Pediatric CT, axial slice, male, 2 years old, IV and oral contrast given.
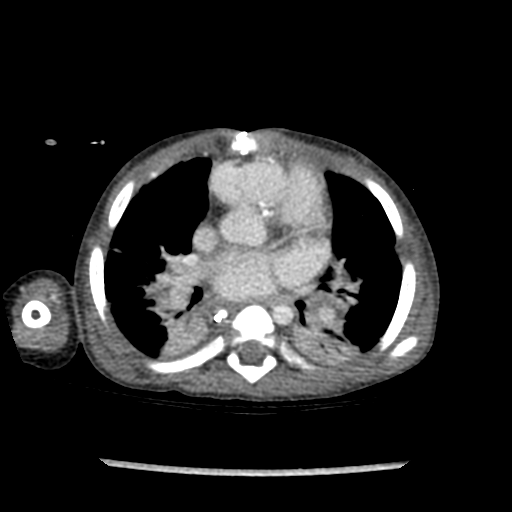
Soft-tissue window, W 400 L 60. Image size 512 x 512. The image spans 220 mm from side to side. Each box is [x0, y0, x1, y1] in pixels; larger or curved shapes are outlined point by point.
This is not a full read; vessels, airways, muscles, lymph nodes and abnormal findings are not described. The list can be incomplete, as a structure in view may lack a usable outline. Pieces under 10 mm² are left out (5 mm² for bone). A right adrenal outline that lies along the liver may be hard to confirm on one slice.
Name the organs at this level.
Right lung, heart, esophagus, spinal canal and left lung.
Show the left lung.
Outline 330,174 349,178 361,185 379,203 393,232 393,251 401,269 397,301 387,326 368,348 354,342 345,331 347,315 359,303 364,279 352,273 346,265 348,258 339,256 334,250 335,209 327,178.
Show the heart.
Outline 233,157 296,162 316,172 328,209 329,249 324,266 308,281 275,295 246,301 227,299 216,290 214,272 227,247 219,224 219,216 226,206 212,189 210,173 216,165.
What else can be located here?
Right lung: outline 195,158 204,158 210,165 205,180 207,208 191,233 189,250 171,253 163,243 158,243 157,258 162,262 162,268 145,275 144,280 135,285 142,290 142,310 158,318 155,326 164,333 155,353 150,354 137,347 118,325 112,312 114,302 106,295 104,271 110,252 124,253 113,244 113,239 132,200 145,186 174,166
Esophagus: [211, 306, 230, 323]
Spinal canal: [238, 341, 264, 363]
Bones: outline 32,300 40,301 49,310 50,319 41,327 29,327 24,323 22,319 22,310 25,305; outline 95,248 98,248 101,251 103,260 103,291 105,300 105,304 103,307 103,319 94,302 89,277 90,258; [109, 182, 133, 226]; outline 219,337 221,337 223,340 222,348 213,356 208,358 199,365 174,372 161,372 151,367 152,364 156,363 174,362 177,360 182,360 205,348; outline 232,353 234,353 237,356 238,362 242,366 260,367 267,356 271,356 275,360 275,365 258,379 251,382 236,371 228,363 228,357; [232, 136, 256, 151]; outline 252,305 257,305 263,308 271,318 273,329 272,331 264,335 265,338 273,338 273,345 271,346 264,344 257,339 247,339 244,341 234,342 234,339 241,334 237,329 233,327 232,322 242,310; [281, 344, 308, 367]; outline 368,180 377,184 383,189 393,202 401,220 402,232 400,235 395,231 381,202 368,186; outline 407,264 410,264 413,267 415,273 415,288 413,299 407,316 397,335 386,347 382,349 382,339 392,321 396,310 400,296 403,274; [391, 337, 416, 356]
Skin surface: outline 206,128 287,128 328,138 366,156 399,187 425,231 439,280 435,333 419,362 388,381 329,400 197,400 178,391 133,389 110,381 92,366 81,347 67,363 53,369 33,365 20,352 4,307 9,288 19,278 38,270 51,270 70,281 74,277 78,250 90,217 118,171 161,140